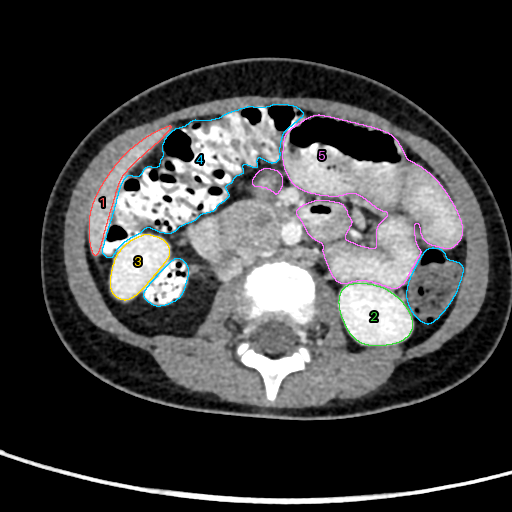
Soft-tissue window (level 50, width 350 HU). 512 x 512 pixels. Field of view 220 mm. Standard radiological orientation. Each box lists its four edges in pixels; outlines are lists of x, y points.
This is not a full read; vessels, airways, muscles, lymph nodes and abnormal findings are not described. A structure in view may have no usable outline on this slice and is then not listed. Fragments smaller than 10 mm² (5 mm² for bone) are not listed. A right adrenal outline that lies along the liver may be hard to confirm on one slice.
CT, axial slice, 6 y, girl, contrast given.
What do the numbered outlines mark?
1: liver
2: left kidney
3: right kidney
4: large intestine
5: small intestine
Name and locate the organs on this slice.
The liver is at outline (169, 125) (171, 127) (163, 137) (122, 176) (115, 193) (99, 251) (94, 255) (89, 242) (89, 215) (92, 203) (100, 186) (114, 165) (130, 148) (151, 133). Large intestine: outline (272, 104) (293, 105) (303, 112) (302, 117) (283, 133) (276, 162) (259, 157) (257, 167) (244, 164) (243, 173) (225, 187) (229, 196) (224, 201) (213, 211) (201, 214) (175, 231) (164, 233) (147, 227) (125, 241) (112, 257) (102, 253) (123, 179) (127, 175) (138, 176) (147, 166) (158, 166) (163, 155) (162, 144) (172, 130) (195, 119) (210, 120) (247, 106); left=143, top=258, right=188, bottom=306; outline (432, 247) (441, 249) (448, 259) (459, 262) (463, 267) (463, 272) (457, 291) (448, 306) (437, 319) (427, 324) (420, 321) (411, 311) (406, 298) (406, 290) (410, 276) (421, 255) (426, 249). Right kidney: outline (143, 234) (150, 234) (163, 239) (169, 247) (169, 256) (136, 295) (129, 299) (120, 299) (112, 293) (110, 288) (110, 275) (114, 259) (126, 243). Small intestine: left=252, top=168, right=282, bottom=194; outline (318, 114) (391, 134) (406, 157) (439, 182) (457, 210) (462, 235) (451, 248) (427, 243) (422, 238) (419, 225) (414, 225) (415, 240) (421, 252) (404, 283) (397, 288) (366, 280) (336, 281) (324, 258) (322, 244) (307, 233) (296, 214) (300, 206) (314, 200) (339, 202) (352, 221) (345, 238) (369, 248) (376, 246) (377, 226) (387, 215) (355, 193) (319, 195) (304, 191) (291, 182) (282, 159) (284, 136) (304, 119). The duodenum is at left=254, top=188, right=269, bottom=199. The left kidney is at outline (353, 283) (380, 286) (397, 296) (411, 315) (412, 329) (409, 335) (399, 342) (386, 345) (368, 345) (356, 340) (344, 324) (338, 303) (341, 290). Skeleton at outline (242, 345) (246, 345) (254, 352) (271, 360) (278, 360) (288, 357) (301, 349) (304, 349) (307, 352) (308, 359) (301, 369) (287, 374) (280, 382) (275, 396) (273, 398) (269, 398) (262, 375) (255, 368) (245, 364) (242, 360) (238, 350); outline (277, 262) (285, 262) (304, 270) (313, 282) (313, 298) (309, 304) (310, 313) (303, 322) (296, 320) (282, 310) (252, 314) (254, 302) (246, 292) (247, 279) (255, 269) (265, 264). The outer skin contour is at outline (252, 57) (310, 60) (376, 80) (399, 92) (437, 120) (477, 165) (510, 226) (510, 328) (483, 365) (458, 385) (413, 405) (358, 417) (325, 420) (242, 417) (179, 409) (130, 395) (90, 373) (64, 346) (46, 308) (40, 267) (44, 213) (64, 164) (103, 118) (140, 92) (202, 66).